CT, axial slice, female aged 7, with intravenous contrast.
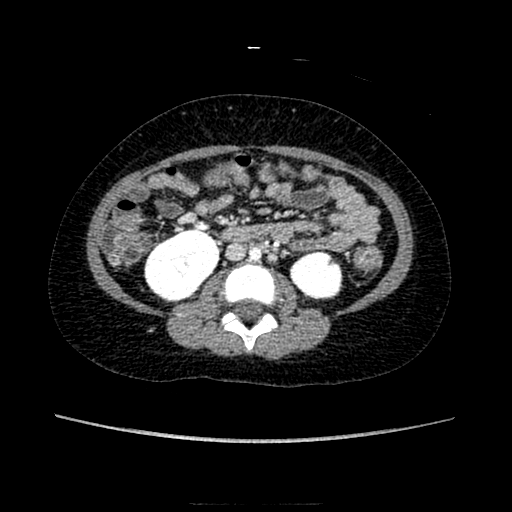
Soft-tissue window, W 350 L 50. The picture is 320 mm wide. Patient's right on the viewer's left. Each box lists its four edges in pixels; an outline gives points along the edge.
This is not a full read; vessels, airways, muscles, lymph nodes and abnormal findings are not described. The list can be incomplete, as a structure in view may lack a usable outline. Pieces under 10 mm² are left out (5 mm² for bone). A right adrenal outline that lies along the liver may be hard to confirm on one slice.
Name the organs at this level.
Small intestine, large intestine, right kidney and left kidney.
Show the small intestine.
Outline (169, 166) (175, 166) (181, 173) (195, 181) (200, 187) (199, 192) (195, 196) (190, 197) (170, 187) (152, 187) (149, 189) (150, 194) (147, 198) (140, 203) (126, 195) (128, 189) (133, 184) (139, 181) (143, 181) (150, 174) (158, 172); left=154, top=199, right=184, bottom=218; outline (228, 194) (233, 197) (233, 200) (228, 205) (214, 212) (207, 218) (199, 215) (194, 208) (195, 203) (198, 201) (209, 200); outline (264, 162) (273, 165) (280, 182) (292, 183) (293, 191) (319, 184) (330, 191) (345, 182) (354, 186) (368, 204) (379, 208) (377, 218) (381, 229) (376, 241) (368, 243) (360, 240) (345, 251) (297, 251) (269, 236) (251, 241) (223, 241) (221, 233) (227, 227) (275, 221) (318, 222) (324, 226) (320, 232) (322, 236) (337, 230) (328, 219) (337, 210) (333, 198) (314, 209) (304, 209) (283, 206) (266, 197) (264, 191) (267, 185) (256, 178) (258, 168); left=248, top=184, right=260, bottom=199; left=256, top=207, right=272, bottom=215.
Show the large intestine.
At left=101, top=199, right=151, bottom=266; left=204, top=154, right=253, bottom=188; left=276, top=160, right=297, bottom=178; left=300, top=164, right=320, bottom=183; left=328, top=176, right=343, bottom=187; left=352, top=245, right=382, bottom=275.
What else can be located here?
Right kidney: outline (190, 230) (204, 232) (213, 240) (218, 249) (217, 262) (190, 295) (180, 300) (165, 299) (151, 289) (146, 279) (145, 267) (148, 256) (163, 241)
Left kidney: left=290, top=252, right=341, bottom=298
Bones: outline (229, 313) (233, 314) (235, 316) (234, 318) (248, 330) (251, 330) (257, 325) (262, 318) (267, 314) (273, 318) (276, 323) (276, 326) (268, 332) (264, 332) (257, 336) (253, 342) (252, 347) (248, 349) (245, 345) (244, 340) (239, 334) (224, 328) (225, 324) (223, 322) (223, 318) (225, 315); left=226, top=265, right=274, bottom=302
Skin surface: outline (220, 94) (286, 96) (333, 108) (371, 131) (423, 185) (437, 209) (445, 232) (451, 289) (436, 333) (407, 364) (378, 377) (341, 385) (280, 388) (210, 379) (151, 383) (123, 377) (96, 365) (74, 349) (61, 334) (50, 307) (48, 271) (58, 227) (78, 187) (121, 140) (148, 120) (190, 100)